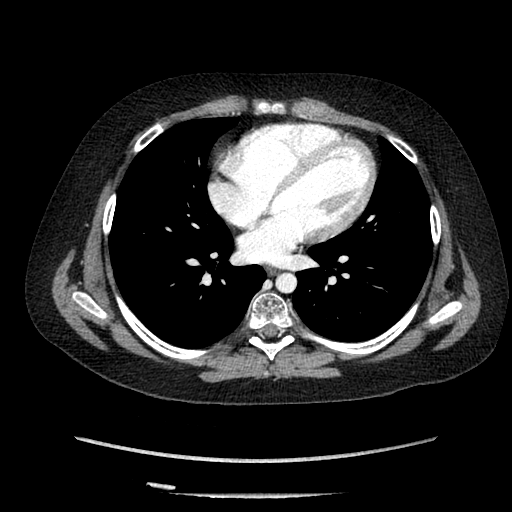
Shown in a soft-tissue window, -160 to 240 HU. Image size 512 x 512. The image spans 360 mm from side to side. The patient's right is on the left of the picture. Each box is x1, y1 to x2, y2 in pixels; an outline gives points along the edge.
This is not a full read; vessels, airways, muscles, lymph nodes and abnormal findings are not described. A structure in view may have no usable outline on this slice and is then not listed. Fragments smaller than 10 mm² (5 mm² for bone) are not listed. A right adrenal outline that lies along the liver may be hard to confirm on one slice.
Axial CT image, male, 13 years old, with intravenous and oral contrast.
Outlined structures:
| Structure | Location |
|---|---|
| Right lung | outline [202, 118, 234, 118, 237, 121, 217, 137, 209, 150, 205, 163, 205, 187, 211, 207, 231, 236, 233, 247, 227, 260, 232, 266, 260, 266, 265, 278, 232, 331, 202, 347, 182, 347, 150, 330, 122, 296, 110, 258, 109, 237, 118, 190, 132, 161, 167, 130, 182, 122] with a hole [191, 221, 200, 228, 193, 228, 189, 224] with a hole [212, 251, 219, 255, 217, 265, 209, 257] with a hole [188, 257, 195, 257, 202, 265, 188, 266, 183, 262] with a hole [206, 270, 212, 275, 212, 283, 199, 286, 197, 283] |
| Heart | outline [271, 122, 311, 122, 342, 130, 361, 140, 376, 164, 375, 182, 359, 215, 342, 231, 314, 243, 285, 265, 246, 259, 239, 251, 228, 224, 214, 208, 208, 192, 210, 173, 220, 152, 245, 131] |
| Spinal canal | outline [269, 324, 275, 325, 280, 333, 280, 335, 273, 340, 268, 340, 262, 335, 263, 329] |
| Esophagus | x1=266 y1=266 x2=276 y2=275 |
| Left lung | outline [382, 138, 414, 166, 425, 189, 429, 201, 431, 261, 415, 298, 393, 324, 367, 339, 341, 341, 316, 332, 302, 320, 292, 301, 298, 285, 296, 275, 320, 266, 308, 252, 309, 248, 345, 232, 362, 216, 382, 167, 379, 141] with a hole [371, 213, 376, 217, 366, 223, 365, 219] with a hole [344, 253, 350, 258, 341, 264, 336, 260] with a hole [343, 271, 350, 275, 348, 280, 340, 276] with a hole [329, 275, 335, 275, 338, 281, 325, 292, 323, 286] with a hole [371, 283, 382, 285, 388, 292, 377, 290] |
| Skeleton | outline [75, 292, 88, 296, 105, 313, 105, 315, 103, 317, 99, 317, 92, 312, 86, 311, 73, 303, 71, 298]; outline [113, 196, 115, 198, 115, 205, 111, 219, 111, 225, 109, 229, 105, 231, 103, 226, 104, 211, 107, 202]; outline [119, 301, 123, 303, 147, 330, 163, 342, 176, 348, 185, 350, 195, 350, 200, 352, 200, 354, 195, 357, 183, 359, 167, 355, 154, 348, 141, 338, 128, 323, 120, 309]; outline [156, 125, 159, 125, 161, 127, 161, 130, 144, 146, 140, 149, 136, 149, 136, 143, 150, 129]; outline [264, 291, 273, 292, 280, 298, 285, 305, 287, 310, 287, 316, 290, 320, 290, 323, 288, 325, 281, 327, 274, 323, 270, 318, 260, 327, 252, 327, 250, 325, 254, 303]; outline [286, 336, 290, 336, 293, 339, 292, 341, 277, 351, 272, 358, 270, 358, 264, 350, 250, 341, 252, 337, 256, 337, 265, 344, 275, 344, 281, 341]; outline [263, 102, 270, 105, 279, 103, 283, 106, 284, 110, 281, 113, 272, 111, 261, 112, 258, 110, 258, 106]; outline [413, 308, 415, 309, 415, 312, 407, 325, 394, 338, 374, 351, 368, 353, 348, 353, 334, 349, 319, 340, 321, 339, 344, 344, 358, 344, 367, 342, 386, 332]; outline [391, 138, 396, 138, 403, 143, 413, 154, 415, 160, 412, 161, 409, 159, 391, 141]; outline [433, 207, 437, 211, 440, 224, 439, 239, 437, 241, 435, 241, 432, 237, 432, 230, 430, 224, 430, 211]; outline [452, 302, 458, 302, 460, 304, 460, 307, 454, 313, 434, 323, 430, 320, 445, 306] |
| Outer skin contour | outline [198, 72, 354, 74, 404, 88, 435, 109, 458, 138, 477, 174, 495, 222, 510, 281, 509, 298, 488, 356, 449, 381, 417, 385, 380, 397, 327, 403, 223, 405, 160, 399, 117, 385, 82, 366, 48, 341, 35, 327, 26, 306, 26, 269, 36, 232, 68, 162, 93, 124, 119, 100, 154, 82] |